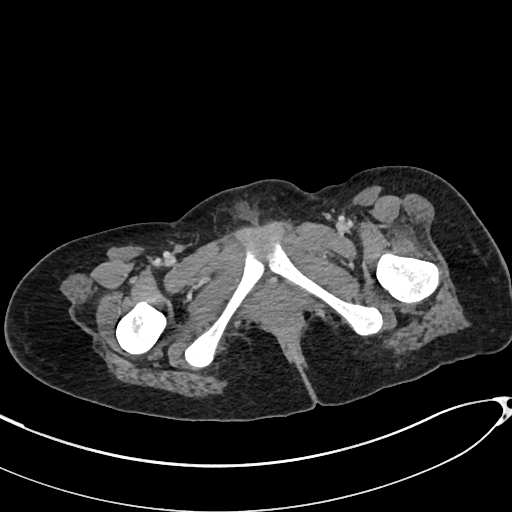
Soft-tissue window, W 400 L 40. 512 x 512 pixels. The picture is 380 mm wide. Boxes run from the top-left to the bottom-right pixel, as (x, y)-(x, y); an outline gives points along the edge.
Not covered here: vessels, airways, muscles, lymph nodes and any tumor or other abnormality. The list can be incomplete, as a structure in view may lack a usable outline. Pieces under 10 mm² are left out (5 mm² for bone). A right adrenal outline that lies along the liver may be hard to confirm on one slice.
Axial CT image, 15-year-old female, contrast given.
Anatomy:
Right proximal femur: (116, 301)-(165, 354)
Left proximal femur: (375, 253)-(438, 302)
Other bones: outline (248, 253) (262, 265) (262, 273) (227, 321) (216, 344) (211, 361) (204, 366) (193, 366) (185, 358) (185, 351) (205, 333) (223, 313) (242, 279); outline (277, 244) (302, 275) (328, 293) (347, 303) (375, 308) (382, 318) (380, 328) (372, 333) (358, 333) (353, 326) (325, 300) (273, 271) (270, 266) (270, 261) (274, 256)
Skin surface: outline (382, 166) (410, 166) (431, 172) (450, 184) (470, 205) (510, 268) (509, 345) (493, 353) (448, 363) (417, 379) (351, 403) (320, 405) (285, 417) (251, 421) (181, 421) (111, 409) (43, 383) (28, 373) (8, 348) (2, 326) (14, 290) (35, 264) (67, 242) (131, 224) (171, 222) (219, 192) (253, 182) (282, 180) (304, 190) (315, 191)